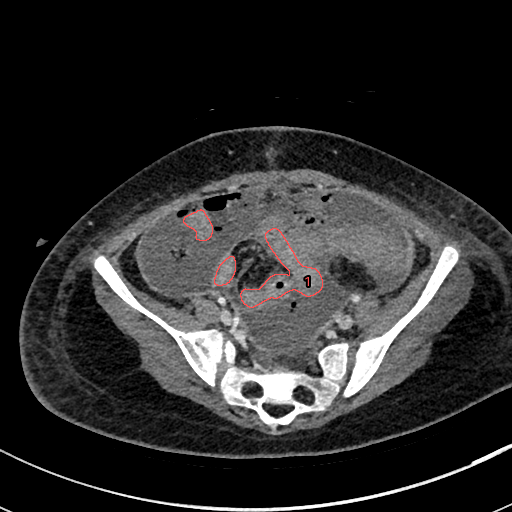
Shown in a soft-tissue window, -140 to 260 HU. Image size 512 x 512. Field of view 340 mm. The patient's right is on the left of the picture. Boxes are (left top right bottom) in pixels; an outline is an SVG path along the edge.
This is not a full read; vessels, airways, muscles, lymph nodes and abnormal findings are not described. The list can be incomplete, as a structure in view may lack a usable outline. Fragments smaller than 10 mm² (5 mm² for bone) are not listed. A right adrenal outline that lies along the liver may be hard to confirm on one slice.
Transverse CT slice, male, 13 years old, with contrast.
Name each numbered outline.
1: small intestine
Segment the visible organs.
Small intestine: (183 209 212 240); (214 256 235 285); outline M272 228H276L281 232L297 260L303 266L315 268L319 272L322 279V287L318 292L310 296H306L293 289L277 298L271 297L253 307H249L241 300L240 293L243 289H258L274 274H289V271L280 262L266 241L265 233Z
Bones: outline M100 256L108 261L137 302L169 326L184 333L215 330L221 334L222 352L220 360L215 366L216 371L212 386L200 377L189 364L171 334L150 317L132 307L112 289L94 265L96 259Z; outline M334 344H347L345 371L336 381L339 388L335 396L323 409L298 413L286 424H268L251 407L229 403L224 396L221 383L229 368L256 375L293 373L322 379L325 377V372L319 361V354L326 347Z with a hole M250 379L257 381L264 388V395L261 398L245 399L240 394V383Z with a hole M298 383H303L315 394L317 408L305 406L291 399V390Z with a hole M270 399L277 402H291L295 408L282 418H272L261 408V404Z; (224 341 234 363); outline M448 246L457 252V259L435 293L392 340L372 376L356 392L346 396L344 391L351 379L356 363V354L360 345L365 341L382 336L412 309L422 295L442 252Z
Skin surface: outline M254 126H297L322 130L373 146L451 186L510 229L509 390L431 427L390 441L332 455L286 459H214L146 449L73 425L41 404L24 375L18 328L26 294L49 248L108 193L160 157L207 134Z